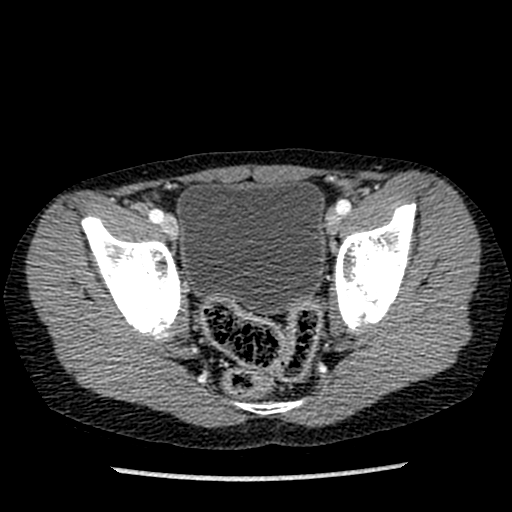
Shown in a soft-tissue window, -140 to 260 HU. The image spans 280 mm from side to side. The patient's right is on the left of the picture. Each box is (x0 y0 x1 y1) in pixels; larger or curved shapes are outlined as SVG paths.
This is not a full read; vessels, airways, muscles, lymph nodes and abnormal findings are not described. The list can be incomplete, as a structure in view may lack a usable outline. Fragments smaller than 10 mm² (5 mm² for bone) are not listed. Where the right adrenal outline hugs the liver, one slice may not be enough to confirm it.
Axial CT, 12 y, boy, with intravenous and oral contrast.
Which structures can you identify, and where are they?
The large bowel is at outline M214 300L233 302L244 311L269 320L282 333L294 308L309 300H319L322 304L319 336L311 364L303 377L288 382L263 369L243 365L216 348L207 338L201 322L202 307Z; (335 179 360 192). The bladder is at outline M290 182L312 184L323 197V265L313 293L275 312L252 309L232 299L197 295L183 264L178 217L182 193L198 185Z. The rectum is at (220 368 273 399). Bone at outline M90 216L98 218L116 239L134 243L155 241L164 245L171 254L179 280L180 303L173 320L175 333L170 339L162 341L150 332L142 333L126 320L100 272L82 226V221Z; outline M300 400L302 402L298 406L292 407L284 412H274L263 416H260L257 413L248 409H244L235 403L238 402L250 404L255 402L261 403L269 401L273 403H285Z; outline M412 203L415 204L413 225L398 292L378 321L362 322L352 329L342 317L335 289L339 249L348 236L387 225L397 208Z. The body surface (skin) is at outline M278 148L351 152L417 162L448 177L479 207L510 265V298L489 359L471 392L460 402L435 415L375 435L317 447H263L240 451L188 449L141 441L89 427L53 409L40 393L22 359L2 298V288L16 245L40 209L69 186L122 168L202 152Z.